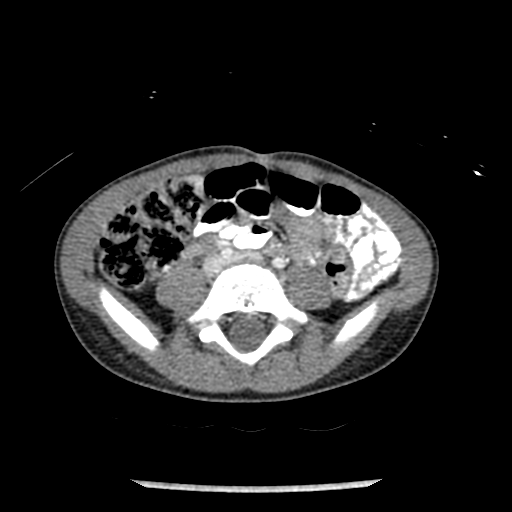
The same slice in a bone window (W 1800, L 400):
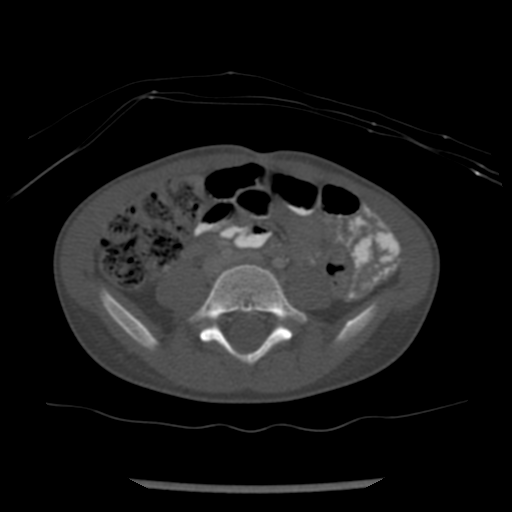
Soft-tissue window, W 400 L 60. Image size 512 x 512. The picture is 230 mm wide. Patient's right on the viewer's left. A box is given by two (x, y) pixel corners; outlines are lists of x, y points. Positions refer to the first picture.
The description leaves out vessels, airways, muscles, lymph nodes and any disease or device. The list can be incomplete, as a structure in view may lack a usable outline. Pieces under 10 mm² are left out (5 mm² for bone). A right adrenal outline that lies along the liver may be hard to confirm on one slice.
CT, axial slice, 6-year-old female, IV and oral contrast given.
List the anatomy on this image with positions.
- Small intestine: outline (242, 163) (262, 163) (301, 177) (333, 180) (360, 195) (395, 236) (400, 255) (395, 278) (378, 293) (353, 306) (346, 301) (355, 277) (352, 256) (340, 245) (331, 245) (323, 250) (319, 270) (303, 267) (287, 255) (270, 254) (255, 247) (228, 247) (197, 265) (183, 265) (180, 255) (190, 233) (210, 206) (204, 176) (212, 169)
- Large intestine: outline (183, 175) (200, 177) (210, 205) (193, 226) (175, 263) (145, 286) (128, 289) (113, 284) (100, 271) (96, 258) (97, 241) (105, 223) (151, 185); (322, 246)-(354, 294)
- Skeleton: outline (103, 290) (107, 291) (113, 298) (148, 329) (157, 341) (157, 343) (152, 349) (143, 346) (133, 339) (112, 319) (102, 304) (103, 303) (101, 296); outline (247, 263) (268, 269) (278, 280) (288, 301) (303, 312) (307, 319) (301, 322) (290, 316) (280, 319) (268, 311) (254, 313) (234, 310) (227, 311) (216, 318) (205, 317) (191, 321) (190, 317) (204, 303) (220, 273) (232, 266); outline (214, 324) (219, 328) (232, 347) (240, 354) (246, 354) (256, 350) (273, 329) (278, 325) (282, 325) (289, 329) (292, 333) (292, 336) (288, 340) (274, 344) (264, 355) (253, 363) (247, 363) (232, 355) (216, 341) (212, 340) (205, 342) (200, 339) (199, 333) (201, 329) (204, 327) (212, 326); outline (372, 303) (375, 305) (375, 307) (373, 309) (373, 314) (367, 323) (355, 334) (349, 336) (343, 341) (337, 341) (337, 335) (344, 326) (346, 321) (357, 315)
- Outer skin contour: outline (208, 146) (231, 146) (255, 154) (298, 152) (321, 158) (388, 192) (420, 219) (437, 250) (437, 282) (418, 331) (393, 361) (352, 383) (296, 399) (220, 403) (180, 397) (133, 383) (109, 371) (90, 355) (68, 322) (56, 286) (55, 250) (66, 221) (82, 202) (116, 178) (172, 154)